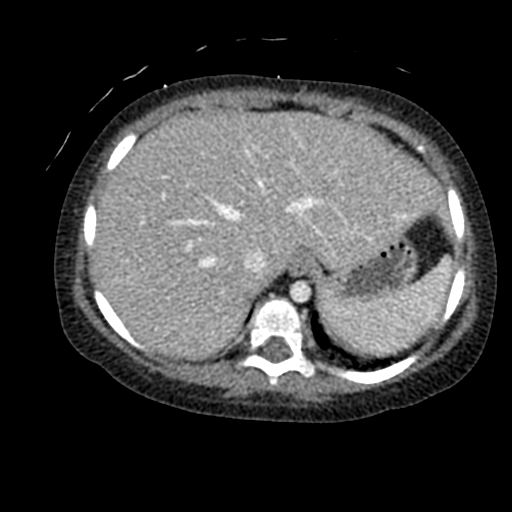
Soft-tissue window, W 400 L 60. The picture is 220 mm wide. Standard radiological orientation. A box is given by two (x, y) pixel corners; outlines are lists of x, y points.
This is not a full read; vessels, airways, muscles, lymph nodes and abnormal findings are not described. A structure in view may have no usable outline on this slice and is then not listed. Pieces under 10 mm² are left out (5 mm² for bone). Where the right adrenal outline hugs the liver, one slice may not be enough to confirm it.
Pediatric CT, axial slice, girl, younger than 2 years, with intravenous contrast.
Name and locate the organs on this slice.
Spinal canal: (262, 338)-(290, 361). Esophagus at (289, 259)-(321, 276). The liver is at outline (212, 112) (314, 113) (376, 132) (403, 150) (435, 181) (447, 204) (452, 234) (450, 236) (444, 231) (438, 210) (431, 208) (416, 215) (357, 264) (341, 272) (328, 267) (308, 251) (290, 252) (283, 269) (258, 290) (234, 333) (216, 352) (203, 358) (185, 358) (153, 349) (122, 321) (100, 283) (95, 265) (95, 244) (102, 197) (115, 169) (145, 135) (179, 118). Spleen at outline (445, 254) (451, 257) (451, 263) (442, 311) (432, 326) (405, 349) (381, 356) (362, 353) (339, 338) (318, 308) (318, 302) (327, 298) (370, 302) (402, 292) (417, 283). Stomach: outline (400, 236) (406, 236) (413, 243) (418, 254) (417, 273) (406, 287) (373, 299) (358, 299) (336, 294) (325, 285) (326, 280) (331, 276) (355, 268) (383, 244). Bones at (84, 206)-(96, 245); outline (96, 292) (99, 292) (106, 299) (127, 330) (129, 335) (140, 346) (131, 343) (112, 327) (105, 318) (98, 305) (95, 296); (108, 135)-(135, 169); outline (272, 300) (283, 300) (294, 309) (299, 322) (299, 327) (294, 331) (301, 335) (300, 351) (303, 359) (313, 368) (313, 372) (310, 375) (307, 376) (296, 369) (289, 369) (278, 375) (275, 378) (275, 383) (271, 383) (270, 380) (273, 377) (261, 368) (244, 364) (249, 357) (254, 355) (271, 363) (279, 363) (294, 354) (285, 338) (281, 335) (272, 334) (262, 343) (252, 346) (252, 331) (257, 327) (255, 324) (256, 315) (266, 303); outline (411, 357) (414, 360) (402, 371) (379, 382) (361, 383) (350, 380) (340, 375) (341, 373) (346, 372) (374, 372) (387, 368); (444, 270)-(464, 319); (448, 190)-(463, 238). The skin surface is at outline (216, 74) (329, 80) (382, 88) (422, 107) (451, 135) (469, 163) (483, 196) (493, 235) (497, 272) (495, 306) (487, 340) (475, 364) (459, 381) (413, 405) (357, 420) (333, 423) (243, 420) (193, 413) (146, 398) (119, 383) (71, 344) (62, 327) (56, 302) (54, 245) (62, 203) (80, 160) (107, 122) (136, 98) (172, 82).